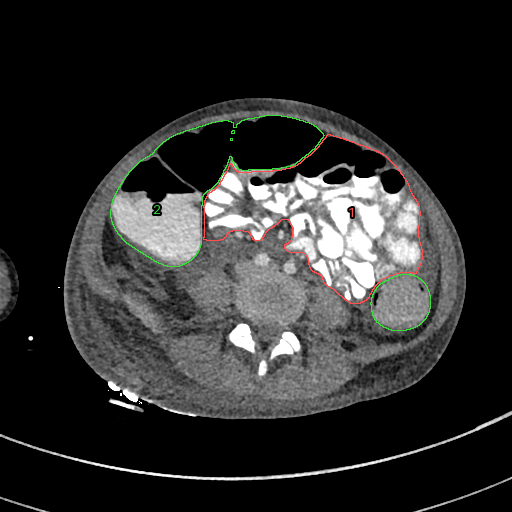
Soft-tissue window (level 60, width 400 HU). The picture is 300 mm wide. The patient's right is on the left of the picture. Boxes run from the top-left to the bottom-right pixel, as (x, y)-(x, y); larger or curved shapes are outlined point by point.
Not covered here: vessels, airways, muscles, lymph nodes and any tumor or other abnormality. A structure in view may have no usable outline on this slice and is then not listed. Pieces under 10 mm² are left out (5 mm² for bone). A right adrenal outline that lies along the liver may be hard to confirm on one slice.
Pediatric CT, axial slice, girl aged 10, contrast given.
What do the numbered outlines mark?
1: small intestine
2: large intestine
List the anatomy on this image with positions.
Large intestine: outline (264, 115) (281, 115) (309, 122) (324, 135) (315, 148) (299, 161) (279, 169) (241, 170) (230, 156) (218, 182) (202, 197) (201, 244) (188, 262) (179, 266) (163, 265) (121, 238) (111, 221) (111, 203) (125, 176) (140, 160) (163, 141) (185, 130) (222, 120) (233, 122) (235, 127) (241, 120); outline (400, 274) (417, 276) (425, 283) (430, 295) (430, 308) (426, 318) (419, 325) (406, 330) (391, 330) (376, 322) (372, 315) (370, 302) (374, 290) (380, 283)
Small intestine: outline (327, 134) (385, 155) (403, 175) (419, 205) (418, 236) (422, 259) (416, 273) (400, 272) (382, 279) (369, 297) (360, 303) (350, 303) (327, 286) (322, 277) (310, 269) (304, 253) (291, 253) (284, 248) (292, 236) (292, 227) (287, 219) (270, 228) (261, 240) (252, 239) (247, 231) (242, 230) (230, 231) (220, 240) (203, 239) (204, 200) (220, 183) (230, 163) (239, 172) (289, 168) (309, 155)
Bones: outline (239, 324) (246, 324) (249, 327) (250, 335) (254, 342) (254, 350) (252, 352) (245, 348) (237, 346) (230, 339) (231, 332); (259, 361)-(265, 375); outline (284, 332) (291, 332) (296, 337) (299, 343) (299, 348) (298, 350) (295, 350) (290, 354) (282, 353) (272, 357) (272, 351) (279, 343)
Skin surface: (1, 251)-(18, 319); outline (241, 98) (304, 102) (354, 120) (397, 153) (424, 180) (448, 214) (459, 237) (465, 261) (463, 305) (443, 353) (432, 368) (412, 385) (377, 399) (303, 417) (243, 420) (194, 417) (159, 408) (152, 401) (115, 383) (107, 383) (76, 348) (64, 311) (64, 272) (74, 230) (92, 193) (124, 156) (152, 134) (190, 112)